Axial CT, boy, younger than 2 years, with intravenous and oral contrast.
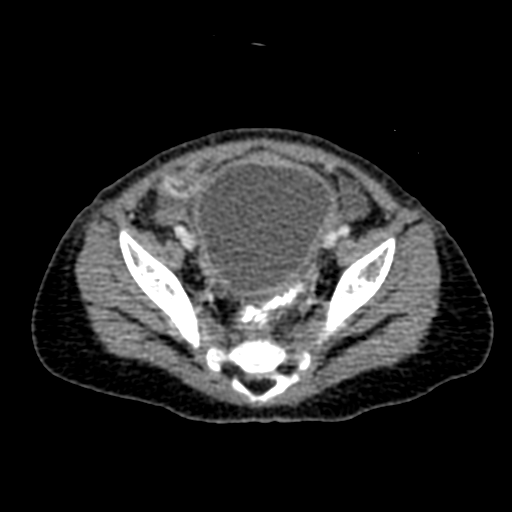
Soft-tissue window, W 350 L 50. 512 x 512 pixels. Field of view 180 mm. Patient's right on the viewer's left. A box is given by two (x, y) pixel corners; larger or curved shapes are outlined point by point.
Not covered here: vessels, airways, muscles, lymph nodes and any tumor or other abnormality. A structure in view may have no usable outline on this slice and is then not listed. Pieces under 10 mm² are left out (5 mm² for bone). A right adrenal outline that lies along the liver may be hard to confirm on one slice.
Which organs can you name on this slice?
Small bowel, large bowel, bladder and rectum.
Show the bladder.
Outline (248, 158) (274, 159) (311, 168) (332, 184) (337, 195) (333, 217) (301, 272) (282, 289) (259, 297) (235, 295) (219, 283) (206, 262) (191, 216) (192, 203) (201, 181) (224, 164).
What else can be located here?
- Small bowel: (155, 169)-(201, 219); (338, 175)-(369, 217)
- Large bowel: (153, 207)-(173, 225); outline (301, 276) (306, 278) (309, 281) (310, 285) (306, 292) (291, 306) (282, 310) (272, 311) (257, 300) (259, 298) (269, 297) (281, 292)
- Rectum: (229, 301)-(276, 337)
- Bone: outline (123, 231) (168, 269) (179, 282) (196, 319) (199, 336) (197, 346) (182, 335) (171, 318) (134, 279) (120, 246) (120, 234); (206, 348)-(224, 370); (228, 341)-(285, 372); outline (294, 375) (297, 376) (297, 379) (294, 382) (289, 384) (280, 393) (273, 395) (265, 400) (253, 400) (249, 395) (239, 391) (232, 384) (234, 380) (237, 381) (253, 397) (257, 398) (264, 395) (276, 385) (277, 380) (274, 376) (283, 376) (289, 379); outline (390, 238) (394, 241) (394, 251) (383, 281) (363, 304) (329, 332) (325, 329) (329, 306) (344, 272) (356, 261)
- Body surface (skin): outline (239, 126) (294, 128) (333, 140) (385, 170) (437, 218) (471, 266) (491, 313) (491, 344) (478, 367) (409, 401) (344, 420) (209, 423) (81, 387) (62, 379) (45, 366) (32, 338) (33, 305) (52, 254) (74, 218) (102, 189) (150, 156) (189, 138)